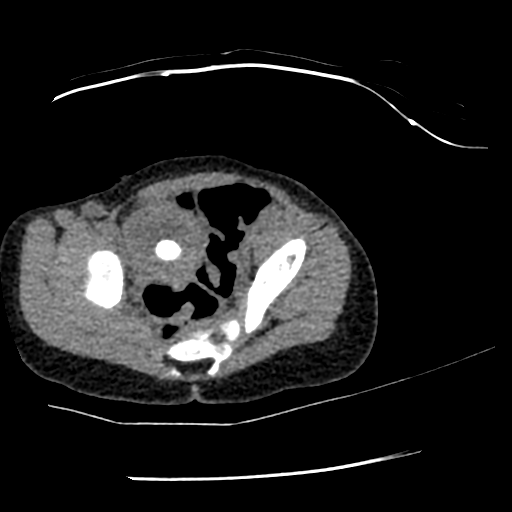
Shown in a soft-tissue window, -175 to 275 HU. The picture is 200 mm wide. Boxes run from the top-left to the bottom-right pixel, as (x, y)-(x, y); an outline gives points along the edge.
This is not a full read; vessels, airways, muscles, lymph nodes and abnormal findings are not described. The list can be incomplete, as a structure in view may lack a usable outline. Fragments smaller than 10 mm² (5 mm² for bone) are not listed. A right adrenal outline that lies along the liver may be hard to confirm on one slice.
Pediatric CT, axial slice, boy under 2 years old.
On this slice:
Large intestine at outline (239, 181) (266, 188) (275, 202) (258, 216) (244, 238) (231, 299) (216, 315) (201, 322) (178, 317) (152, 318) (136, 301) (133, 292) (135, 279) (177, 280) (189, 275) (200, 261) (200, 230) (191, 216) (175, 203) (174, 196) (185, 190). Urinary bladder: outline (153, 206) (169, 206) (181, 210) (191, 218) (198, 230) (197, 259) (193, 269) (183, 276) (149, 278) (142, 275) (130, 259) (122, 233) (124, 224) (136, 211). Rectum at (156, 320)-(195, 342). Skeleton: (85, 251)-(123, 308); outline (198, 333) (207, 333) (207, 340) (221, 350) (224, 349) (224, 344) (228, 344) (231, 348) (229, 355) (218, 364) (218, 368) (213, 374) (210, 374) (208, 372) (216, 360) (211, 356) (190, 360) (181, 360) (171, 356) (168, 353) (170, 348) (174, 345) (186, 340) (196, 339) (197, 338) (195, 335); (222, 320)-(239, 340); outline (293, 239) (303, 240) (306, 247) (301, 265) (289, 283) (265, 309) (259, 324) (247, 332) (245, 330) (247, 295) (256, 274) (261, 265) (275, 251). The outer skin contour is at outline (182, 156) (225, 156) (291, 178) (316, 194) (353, 233) (373, 273) (377, 292) (377, 327) (369, 352) (352, 373) (325, 385) (285, 391) (245, 403) (142, 405) (73, 391) (41, 376) (26, 362) (1, 307) (5, 303) (0, 271) (1, 229) (33, 208) (91, 194) (139, 168).